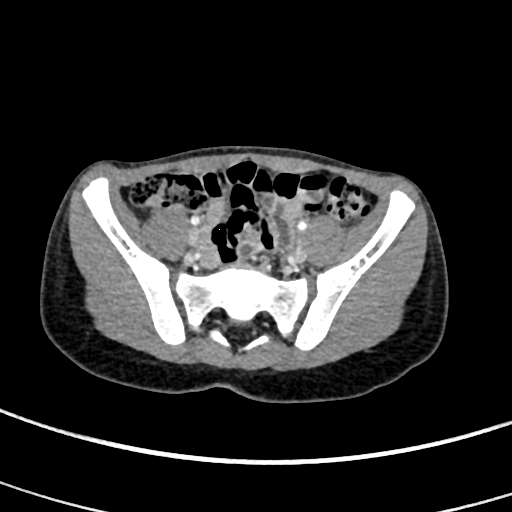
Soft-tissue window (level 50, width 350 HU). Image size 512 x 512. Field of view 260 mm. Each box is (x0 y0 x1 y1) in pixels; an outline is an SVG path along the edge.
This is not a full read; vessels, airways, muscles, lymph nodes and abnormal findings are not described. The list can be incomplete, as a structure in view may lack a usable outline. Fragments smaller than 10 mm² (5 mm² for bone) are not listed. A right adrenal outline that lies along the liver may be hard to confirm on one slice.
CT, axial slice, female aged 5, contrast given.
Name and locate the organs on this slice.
Small intestine: outline M244 160L281 172L326 175L328 182L323 209L297 221L294 244L287 253L261 251L221 269H206L197 246L208 209V196L201 177L206 172Z
Large intestine: outline M165 171L189 172L196 175L205 192V208L198 212H189L173 205L152 208L134 207L128 198L132 186L142 178Z; (326 176 370 223)
Skeleton: outline M98 178L107 180L111 208L129 238L168 270L170 293L183 326L184 339L180 343L166 342L156 330L148 300L135 274L102 229L82 195L90 183Z; outline M231 268L253 270L285 282L305 279L307 297L290 331L283 333L274 316L266 309L257 311L249 319H237L217 305L207 311L196 326L189 322L184 301L176 290L180 275L204 277Z; (212 331 228 345); (246 336 267 349); outline M393 191L405 194L414 204V208L390 244L360 275L346 294L324 337L313 347L301 349L295 343L317 295L318 275L351 259L372 238L386 215Z
Outer skin contour: outline M214 146L292 148L363 168L392 172L412 181L424 194L434 214L447 267V321L434 352L400 378L365 395L339 401L293 404L253 401L218 389L188 394L135 389L98 378L67 358L44 330L39 311V289L49 231L70 184L82 170L99 161L148 160Z